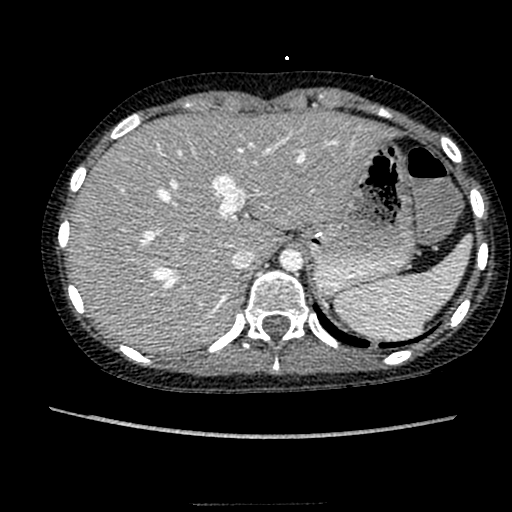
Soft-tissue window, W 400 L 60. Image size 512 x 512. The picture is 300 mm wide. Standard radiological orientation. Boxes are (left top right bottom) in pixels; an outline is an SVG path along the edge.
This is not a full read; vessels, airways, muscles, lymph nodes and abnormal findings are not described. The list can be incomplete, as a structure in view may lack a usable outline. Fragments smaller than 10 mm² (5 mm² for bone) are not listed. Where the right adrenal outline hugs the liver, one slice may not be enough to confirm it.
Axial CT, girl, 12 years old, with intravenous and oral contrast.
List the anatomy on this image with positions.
- Liver: outline M314 111L351 114L400 130L397 136L381 144L367 157L339 215L323 223L287 231L277 249L251 272L230 326L203 348L167 355L147 353L116 340L104 331L87 310L69 263L72 213L82 184L96 161L128 133L164 116Z
- Spinal canal: (263 315 290 336)
- Stomach: outline M392 143L402 151L405 162L415 233L413 258L399 271L321 297L314 282L312 257L304 235L309 228L334 222L343 214L368 160Z
- Left lung: outline M320 314L323 315L340 332L348 336H352L357 340L363 341L364 343L362 345H355L339 339L322 324L319 317Z
- Spleen: outline M468 234L472 237L471 252L461 280L418 335L402 341L374 339L355 331L336 313L333 298L337 294L372 282L427 270L440 262Z
- Large intestine: outline M416 144L428 148L445 164L451 181L463 198V207L450 232L440 241L429 244H421L418 241L414 200L408 176L406 153Z
- Bones: (58 222 68 245); (68 286 83 312); (70 168 85 190); outline M134 115L138 117V123L132 129L122 135L114 137L112 133L116 127L121 122Z; (121 346 147 362); outline M269 272H282L300 284L308 312L316 317L321 328L335 341L334 346L321 340L307 320L303 323V333L300 336L285 339L290 320L283 314L273 313L266 315L261 323L262 329L268 336L267 339L251 337L248 333L250 325L246 321L240 332L226 345L216 351L210 349L231 329L236 317L245 312L252 287L258 276Z; (380 110 387 115); (386 351 409 363); (442 138 460 161); (452 301 469 325); (470 190 483 216); (478 244 487 268)
- Skin surface: outline M288 70L350 72L396 84L428 104L471 147L485 167L510 221V288L493 324L470 351L446 365L417 377L359 387L288 393H183L138 385L107 373L88 357L66 330L44 276L40 251L42 222L62 169L107 114L147 86L200 72L281 73Z